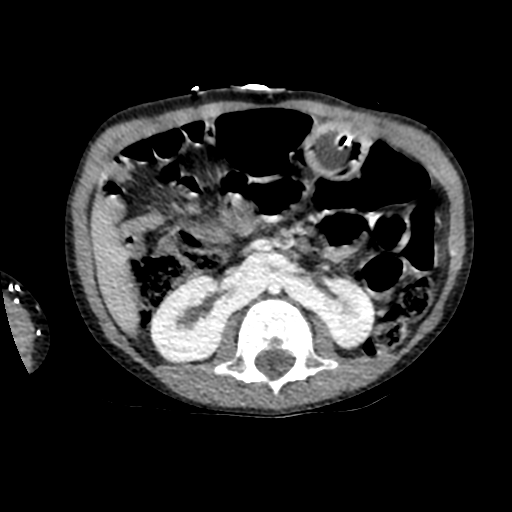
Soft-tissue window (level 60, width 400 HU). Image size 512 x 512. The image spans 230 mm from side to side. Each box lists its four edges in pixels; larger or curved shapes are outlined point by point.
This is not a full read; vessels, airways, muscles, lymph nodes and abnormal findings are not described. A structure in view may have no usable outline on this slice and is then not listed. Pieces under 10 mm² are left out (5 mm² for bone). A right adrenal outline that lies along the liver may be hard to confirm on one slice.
Axial CT, 5 y, boy, with intravenous contrast.
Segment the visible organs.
| Label | Position |
|---|---|
| Liver | outline (96, 194) (103, 204) (117, 237) (134, 289) (137, 325) (133, 334) (125, 331) (110, 313) (98, 281) (91, 233) (92, 210) |
| Small intestine | outline (197, 119) (208, 119) (214, 123) (215, 145) (191, 143) (180, 153) (180, 161) (186, 171) (197, 177) (203, 188) (198, 202) (204, 216) (213, 217) (219, 210) (219, 162) (255, 179) (293, 174) (307, 181) (309, 190) (290, 216) (261, 224) (246, 237) (238, 236) (222, 245) (176, 244) (155, 253) (158, 241) (183, 214) (187, 199) (160, 179) (156, 163) (135, 164) (122, 181) (127, 206) (124, 218) (157, 209) (164, 220) (145, 233) (146, 251) (127, 259) (99, 193) (102, 172) (110, 158) (127, 144); outline (326, 211) (361, 214) (394, 212) (407, 218) (405, 236) (396, 252) (405, 264) (405, 271) (399, 283) (389, 293) (377, 299) (373, 298) (360, 275) (365, 259) (378, 251) (371, 236) (355, 252) (341, 259) (330, 261) (323, 255) (314, 223) (316, 217) |
| Large intestine | outline (174, 247) (221, 250) (225, 253) (225, 260) (218, 269) (199, 273) (169, 292) (159, 302) (147, 328) (143, 330) (139, 327) (138, 299) (128, 261) (141, 255) (160, 255); outline (254, 107) (300, 110) (313, 117) (313, 124) (302, 146) (304, 167) (291, 164) (275, 175) (255, 177) (234, 167) (222, 155) (217, 144) (217, 116) (230, 110); outline (375, 139) (385, 141) (419, 163) (430, 176) (428, 189) (411, 201) (372, 212) (323, 208) (314, 192) (316, 179) (350, 178) (361, 166); outline (418, 204) (429, 206) (434, 212) (435, 220) (436, 261) (429, 272) (432, 282) (430, 304) (421, 318) (408, 325) (406, 336) (399, 346) (377, 355) (367, 355) (362, 351) (363, 342) (378, 325) (386, 310) (397, 300) (402, 288) (414, 276) (399, 251) (408, 235) (411, 211) |
| Right and left kidneys | outline (252, 253) (283, 256) (305, 270) (315, 286) (331, 298) (338, 296) (329, 289) (329, 278) (342, 278) (357, 286) (369, 298) (373, 309) (372, 324) (367, 334) (353, 347) (340, 346) (315, 313) (293, 299) (280, 284) (271, 282) (227, 318) (212, 353) (184, 362) (170, 361) (162, 356) (151, 336) (152, 320) (162, 302) (196, 276) (209, 276) (218, 281) (226, 278) |
| Stomach | outline (328, 122) (347, 124) (362, 133) (368, 141) (367, 149) (359, 167) (345, 178) (329, 177) (316, 171) (309, 164) (305, 154) (305, 144) (311, 133) (321, 124) |
| Bones | outline (266, 300) (281, 300) (295, 307) (309, 328) (313, 353) (333, 360) (337, 365) (334, 368) (321, 369) (301, 380) (287, 381) (276, 393) (267, 381) (245, 382) (228, 373) (216, 373) (214, 369) (228, 362) (237, 352) (239, 332) (251, 307) with a hole (273, 346) (289, 350) (296, 360) (281, 378) (269, 381) (254, 365) (254, 358) (262, 349) |
| Skin surface | left=1, top=281, right=49, bottom=362; outline (231, 86) (241, 86) (251, 92) (266, 92) (271, 88) (316, 92) (412, 118) (434, 131) (447, 145) (465, 176) (471, 197) (474, 226) (471, 265) (459, 303) (444, 328) (420, 355) (390, 379) (349, 399) (298, 415) (250, 417) (221, 414) (183, 403) (158, 391) (124, 368) (99, 344) (84, 322) (70, 286) (64, 243) (66, 203) (79, 160) (96, 130) (114, 114) (137, 104) (198, 89) |